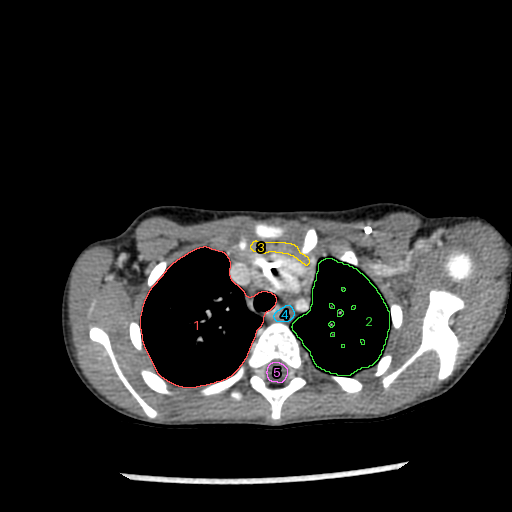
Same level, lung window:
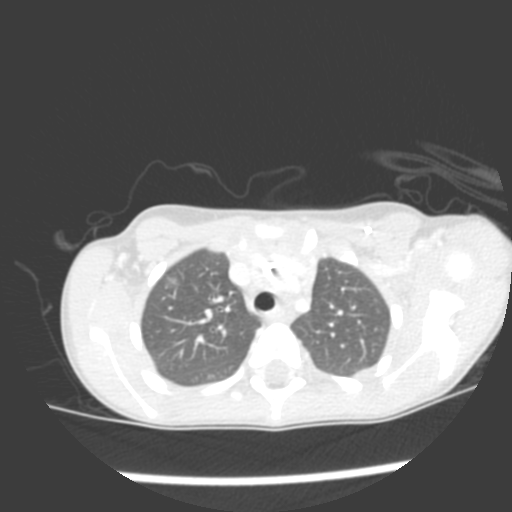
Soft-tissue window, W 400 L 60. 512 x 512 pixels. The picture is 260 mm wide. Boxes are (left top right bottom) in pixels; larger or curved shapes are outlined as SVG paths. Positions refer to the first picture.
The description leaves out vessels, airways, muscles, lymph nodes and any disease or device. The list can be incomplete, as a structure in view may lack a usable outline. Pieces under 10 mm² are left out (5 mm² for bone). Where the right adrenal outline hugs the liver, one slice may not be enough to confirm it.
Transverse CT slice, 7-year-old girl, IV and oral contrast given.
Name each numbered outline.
1: right lung
2: left lung
3: thymus
4: esophagus
5: vertebral canal
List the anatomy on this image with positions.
[{"structure": "vertebral canal", "location": ["(266 362 287 382)"]},
{"structure": "right lung", "location": ["outline M203 246L227 255L230 277L247 296L267 291L275 295L276 302L265 313L246 358L231 376L206 385L182 387L157 373L142 341L140 315L149 290L166 269L188 252Z"]},
{"structure": "left lung", "location": ["outline M325 258L356 268L376 288L389 311V329L378 359L350 375H337L316 366L310 352L291 327L310 309L318 263Z"]},
{"structure": "thymus", "location": ["outline M255 240L262 242H285L294 244L297 246L301 253L308 257L309 263L305 265L295 257L287 253L274 251L261 253L253 251L250 248V245Z"]},
{"structure": "esophagus", "location": ["(273 305 294 321)"]},
{"structure": "bone", "location": ["outline M93 327L101 329L107 335L110 342L111 350L122 375L132 389L156 412V415L154 417H150L144 411L139 402L120 379L114 368L111 358L104 346L99 342H96L91 339L89 336V332Z", "(129 322 141 349)", "(142 371 168 393)", "(148 262 166 285)", "outline M240 369L243 370L241 376L228 387L217 393L212 394L207 395L203 392V390L206 388L231 378Z", "(249 323 300 368)", "outline M255 375L262 379L265 387L269 390L282 389L286 387L296 377L301 378L305 383L284 400L281 405L280 415L278 418L275 419L272 417L271 404L260 392L252 386L250 382L251 378Z", "(256 225 281 237)", "(302 229 317 253)", "(334 377 361 392)", "(341 251 357 264)", "(376 355 391 375)", "outline M433 290L449 293L463 302V307L456 310L448 319V326L459 344L451 372L442 379L438 377L440 358L434 349H429L417 356L387 387H384V378L401 368L419 349L422 342L423 319L430 302V292Z", "(391 305 402 328)", "(447 254 470 279)"]},
{"structure": "body surface (skin)", "location": ["outline M376 203L399 204L433 216L478 217L510 238V301L501 323L464 375L443 394L388 419L371 422H328L281 428L235 425L156 427L110 408L89 390L74 369L62 330V300L70 270L88 246L119 233L144 212L161 206L253 211L339 210Z"]}]